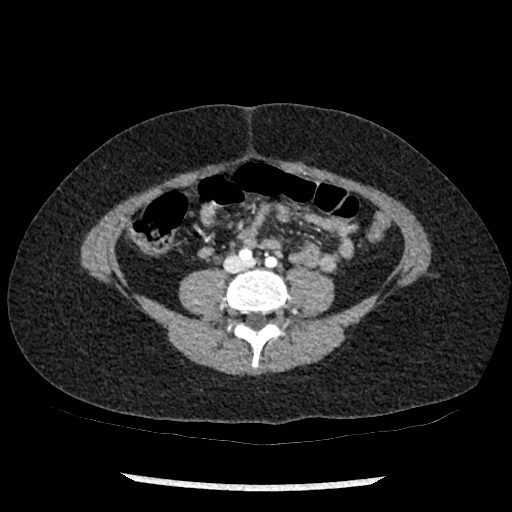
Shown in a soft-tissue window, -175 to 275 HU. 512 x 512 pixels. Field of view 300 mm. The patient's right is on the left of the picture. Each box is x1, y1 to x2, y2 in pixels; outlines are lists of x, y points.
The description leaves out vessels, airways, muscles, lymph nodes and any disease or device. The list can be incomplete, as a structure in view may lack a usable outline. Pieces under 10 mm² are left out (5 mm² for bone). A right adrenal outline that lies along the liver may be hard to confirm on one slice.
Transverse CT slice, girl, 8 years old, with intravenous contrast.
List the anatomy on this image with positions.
| Label | Position |
|---|---|
| Small intestine | outline [247, 160, 266, 161, 353, 192, 360, 199, 361, 213, 359, 231, 353, 239, 352, 256, 333, 273, 288, 261, 289, 252, 300, 248, 304, 240, 329, 253, 336, 249, 338, 239, 315, 225, 301, 220, 281, 221, 273, 213, 265, 220, 259, 237, 282, 241, 281, 249, 252, 249, 240, 244, 238, 232, 258, 211, 264, 200, 261, 196, 248, 197, 239, 205, 221, 209, 216, 222, 209, 228, 205, 227, 199, 215, 197, 183, 206, 176, 226, 173] |
| Large intestine | outline [172, 188, 185, 191, 189, 195, 190, 206, 173, 245, 164, 254, 151, 256, 132, 241, 127, 228, 151, 199]; x1=364 y1=208 x2=391 y2=244 |
| Bones | x1=224 y1=272 x2=289 y2=312; outline [240, 324, 248, 327, 256, 333, 268, 324, 273, 324, 281, 332, 275, 338, 272, 337, 263, 344, 259, 352, 259, 358, 257, 361, 258, 364, 256, 367, 252, 366, 254, 352, 251, 344, 244, 338, 238, 337, 234, 333, 235, 327] |
| Skin surface | outline [281, 102, 339, 110, 382, 126, 441, 171, 477, 213, 510, 272, 510, 298, 489, 358, 476, 382, 463, 393, 445, 401, 387, 415, 356, 419, 314, 417, 266, 424, 162, 421, 122, 415, 80, 401, 45, 379, 24, 356, 14, 337, 8, 315, 7, 289, 24, 234, 53, 191, 106, 141, 154, 116, 210, 104, 248, 106] |